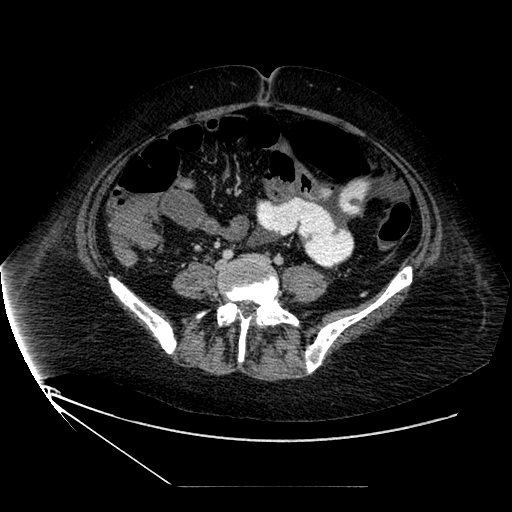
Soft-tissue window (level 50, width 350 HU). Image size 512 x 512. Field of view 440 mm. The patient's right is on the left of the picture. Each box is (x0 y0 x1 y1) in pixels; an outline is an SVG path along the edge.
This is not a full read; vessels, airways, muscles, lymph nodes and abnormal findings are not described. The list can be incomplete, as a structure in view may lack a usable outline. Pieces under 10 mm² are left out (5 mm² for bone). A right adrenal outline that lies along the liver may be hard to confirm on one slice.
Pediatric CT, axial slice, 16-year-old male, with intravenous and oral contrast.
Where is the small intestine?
Outline M181 176L191 177L195 180L196 184L193 191L208 214L222 226H226L235 214L239 213L246 216L248 220L246 234L239 240H227L217 234L187 229L164 216L158 209L168 192Z; outline M256 111L275 114L291 153L314 177L336 186L325 206L336 222L351 232L355 241L353 253L342 264L326 269L309 257L296 233L276 235L256 221V201L267 197L261 178L270 153L267 150L254 148L245 136L226 144L215 131H208L200 152L189 154L166 135L175 128L201 122L211 116H247Z; outline M363 176H369L371 178V185L366 198L364 210L359 215L354 216L346 215L340 212L335 206V200L339 192L346 184Z; 100.0 cm².
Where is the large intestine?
Outline M160 137L172 142L180 151L178 174L161 197L154 212V221H142L134 228L131 245L135 249L136 262L132 266H126L118 259L110 243L105 217L106 201L126 163L148 142Z; outline M306 119L337 124L359 141L366 154L358 174L345 181H336L315 170L298 157L291 145V135L293 129Z; outline M390 178H398L405 184L412 206V222L409 231L399 242L390 248L382 249L376 240V229L380 211L378 188Z; 78.5 cm².
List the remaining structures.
- Bones: outline M110 277L115 278L141 302L169 324L172 330L173 338L176 342L175 347L171 353H168L161 346L159 340L153 334L148 325L112 290L109 282Z; outline M229 302L235 304L244 318L251 317L245 334V350L243 360L241 362L238 361V342L241 332L240 314L238 312L236 314V317L228 324L223 322L220 325L218 323L217 313L219 307Z; outline M269 275L276 278L278 286L272 300L277 301L282 309L293 315L298 320L297 325L286 322H280L274 325H259L256 321V317L257 310L260 305L257 302L253 299L234 300L226 295L236 288H250L256 284H262Z; outline M406 267L411 268V282L366 315L346 327L327 349L321 363L314 370L308 372L305 353L308 347L315 341L319 331L329 323L356 314L375 302L386 290L391 281Z
- Skin surface: outline M227 64L250 66L265 74L282 66H307L344 76L382 96L423 133L447 168L509 280V295L499 333L482 367L439 391L409 403L370 415L325 423H266L253 419L195 415L93 377H62L50 379L42 385L38 383L16 342L2 301L1 261L40 217L86 147L121 110L149 90L178 76Z